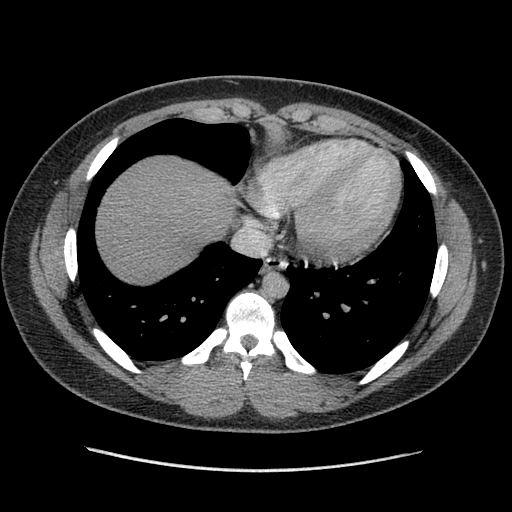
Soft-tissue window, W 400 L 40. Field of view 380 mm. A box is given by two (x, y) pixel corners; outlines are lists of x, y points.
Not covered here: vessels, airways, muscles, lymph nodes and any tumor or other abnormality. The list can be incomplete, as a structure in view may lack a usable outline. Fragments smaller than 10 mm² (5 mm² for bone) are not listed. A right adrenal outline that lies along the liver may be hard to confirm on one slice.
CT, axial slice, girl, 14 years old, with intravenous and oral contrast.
Anatomy:
Spinal canal: (241, 334)-(257, 348)
Right lung: outline (176, 118) (200, 124) (236, 124) (244, 128) (249, 135) (249, 157) (243, 174) (235, 181) (178, 153) (151, 153) (136, 159) (114, 177) (95, 207) (93, 242) (99, 259) (121, 283) (149, 288) (190, 265) (209, 246) (221, 243) (252, 258) (255, 274) (228, 299) (215, 326) (197, 346) (178, 357) (141, 359) (125, 351) (102, 328) (86, 300) (78, 271) (78, 228) (92, 182) (112, 153) (133, 135) (159, 122) with a hole (164, 313) (168, 318) (159, 322) (158, 318) with a hole (181, 315) (187, 318) (182, 324) (179, 322); about 99.6 cm² on this slice
Left lung: outline (404, 161) (413, 169) (429, 195) (435, 226) (435, 261) (423, 306) (407, 332) (369, 365) (343, 373) (318, 369) (298, 352) (282, 326) (282, 305) (290, 290) (288, 269) (334, 272) (353, 266) (371, 254) (390, 234) (402, 209) (405, 178) (401, 164) with a hole (370, 277) (380, 279) (377, 284) (367, 285) (365, 281) with a hole (315, 291) (319, 291) (320, 296) (310, 300) with a hole (362, 299) (367, 299) (369, 304) (364, 306) with a hole (342, 302) (352, 307) (347, 314) (339, 308) with a hole (323, 311) (330, 313) (327, 320) (321, 316); about 87.7 cm² on this slice
Heart: outline (346, 136) (368, 140) (395, 156) (401, 172) (401, 202) (385, 236) (366, 254) (335, 266) (316, 265) (293, 253) (279, 224) (246, 202) (245, 181) (253, 166) (268, 154) (311, 138); about 84.0 cm² on this slice
Esophagus: outline (269, 255) (281, 256) (286, 261) (286, 266) (260, 274) (260, 266) (264, 259); about 2.0 cm² on this slice
Liver: outline (155, 155) (187, 158) (224, 176) (235, 184) (239, 206) (223, 239) (208, 244) (177, 271) (152, 284) (138, 286) (119, 279) (99, 254) (95, 243) (96, 216) (101, 198) (112, 180) (133, 164); about 75.7 cm² on this slice
Skeleton: outline (70, 230) (72, 230) (75, 234) (75, 254) (77, 264) (76, 272) (73, 279) (70, 278) (66, 269) (63, 251) (65, 238); outline (114, 139) (116, 139) (115, 147) (100, 167) (88, 178) (87, 175) (91, 163) (100, 150) (106, 144); outline (96, 329) (107, 336) (125, 353) (132, 364) (138, 370) (137, 372) (131, 371) (119, 364) (102, 347) (94, 334) (94, 330); outline (218, 329) (224, 329) (226, 331) (225, 337) (220, 343) (215, 345) (210, 350) (205, 361) (193, 364) (187, 364) (183, 362) (182, 359) (186, 355) (202, 344) (214, 331); outline (244, 293) (257, 294) (266, 301) (273, 313) (272, 334) (277, 331) (283, 332) (295, 351) (313, 368) (312, 371) (306, 373) (290, 368) (286, 364) (283, 352) (272, 336) (270, 342) (273, 351) (270, 354) (249, 355) (249, 352) (258, 343) (258, 339) (249, 333) (240, 337) (240, 343) (246, 352) (245, 355) (224, 349) (230, 334) (227, 320) (228, 308) (234, 299); (241, 361)-(251, 379); outline (405, 342) (407, 343) (406, 348) (396, 361) (377, 377) (365, 383) (361, 383) (361, 381) (371, 369) (382, 358) (396, 347); outline (407, 152) (413, 154) (426, 167) (434, 181) (434, 192) (430, 191) (424, 185) (414, 169) (406, 153); outline (442, 246) (445, 247) (448, 255) (447, 269) (441, 287) (439, 291) (434, 295) (430, 288) (434, 275) (438, 251)
Outer skin contour: outline (225, 74) (306, 80) (365, 94) (425, 123) (447, 140) (477, 174) (499, 220) (504, 254) (503, 277) (493, 315) (481, 342) (465, 364) (439, 387) (391, 411) (322, 431) (201, 431) (139, 419) (91, 403) (54, 380) (31, 355) (1, 290) (0, 252) (1, 233) (8, 213) (35, 163) (68, 128) (110, 100) (156, 84)